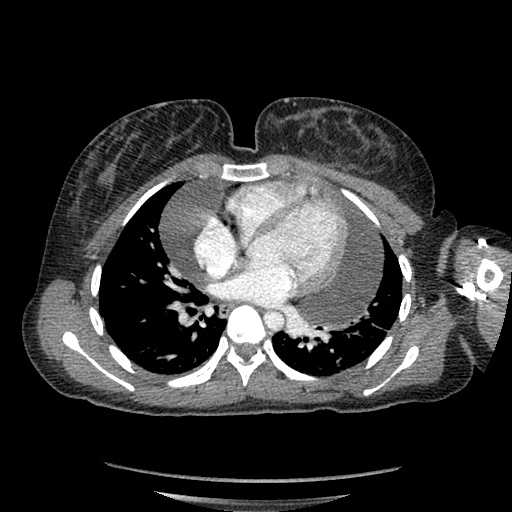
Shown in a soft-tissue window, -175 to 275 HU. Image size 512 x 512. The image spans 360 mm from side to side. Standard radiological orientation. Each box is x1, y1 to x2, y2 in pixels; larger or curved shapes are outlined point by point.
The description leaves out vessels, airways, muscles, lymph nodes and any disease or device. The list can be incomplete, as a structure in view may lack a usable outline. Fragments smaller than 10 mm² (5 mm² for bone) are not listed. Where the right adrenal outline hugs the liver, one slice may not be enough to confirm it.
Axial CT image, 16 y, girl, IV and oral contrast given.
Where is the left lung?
Outline [385, 245, 391, 248, 397, 258, 402, 276, 402, 297, 397, 317, 380, 343, 363, 361, 328, 376, 311, 375, 283, 361, 272, 344, 272, 337, 277, 332, 283, 332, 294, 339, 299, 338, 303, 346, 311, 349, 319, 342, 326, 342, 331, 332, 356, 323, 368, 313, 368, 306, 381, 279].
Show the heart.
Outline [286, 178, 315, 183, 329, 190, 341, 202, 348, 228, 335, 276, 312, 293, 282, 302, 253, 302, 221, 292, 202, 271, 194, 250, 196, 233, 204, 213, 228, 188].
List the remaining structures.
Right breast: outline [188, 99, 211, 100, 225, 109, 232, 128, 231, 147, 222, 152, 188, 156, 158, 172, 110, 213, 85, 248, 73, 252, 67, 250, 57, 234, 56, 211, 70, 170, 85, 147, 103, 129, 134, 110]
Right lung: outline [176, 183, 178, 187, 165, 202, 156, 226, 147, 227, 152, 233, 156, 231, 165, 255, 165, 260, 157, 261, 156, 265, 165, 269, 161, 282, 174, 293, 182, 297, 196, 291, 206, 301, 197, 304, 173, 299, 163, 309, 166, 313, 169, 310, 176, 313, 180, 332, 194, 326, 205, 329, 207, 319, 212, 317, 224, 325, 215, 348, 209, 353, 206, 349, 200, 359, 194, 357, 189, 366, 180, 364, 170, 368, 161, 364, 153, 370, 130, 357, 108, 331, 100, 312, 100, 282, 104, 266, 133, 216, 157, 192] with a hole [193, 328, 198, 331, 198, 338, 192, 343, 189, 334] with a hole [169, 352, 178, 356, 166, 364, 154, 359, 158, 354]
Esophagus: x1=219 y1=301 x2=233 y2=316
Spinal canal: outline [243, 343, 250, 343, 254, 345, 255, 352, 252, 356, 248, 358, 243, 358, 237, 354, 236, 347, 239, 344]
Left breast: outline [286, 97, 327, 98, 352, 103, 379, 114, 402, 130, 416, 145, 430, 171, 434, 187, 431, 214, 427, 217, 422, 215, 387, 187, 364, 177, 302, 157, 259, 153, 255, 143, 258, 117, 267, 105]
Bones: outline [66, 331, 70, 331, 77, 338, 79, 346, 83, 351, 102, 368, 107, 372, 127, 382, 134, 389, 131, 391, 109, 378, 84, 355, 68, 347, 62, 340, 64, 332]; outline [90, 308, 93, 308, 97, 312, 102, 321, 102, 333, 100, 335, 94, 329, 91, 322, 89, 315]; outline [97, 266, 100, 267, 101, 272, 97, 292, 95, 295, 93, 295, 91, 292, 91, 278]; outline [112, 345, 116, 347, 128, 359, 130, 367, 133, 372, 130, 372, 123, 368, 113, 358, 109, 351, 109, 347]; outline [162, 182, 165, 183, 150, 195, 124, 223, 123, 221, 128, 212, 138, 200, 148, 190]; outline [223, 336, 226, 339, 228, 346, 207, 380, 199, 384, 181, 387, 174, 387, 170, 385, 169, 383, 171, 380, 193, 373, 204, 366, 215, 353, 220, 343, 220, 339]; outline [263, 162, 269, 174, 266, 177, 260, 179, 250, 181, 239, 181, 225, 179, 221, 176, 223, 172, 223, 166, 225, 164, 241, 166, 259, 164]; outline [241, 306, 248, 306, 251, 308, 257, 314, 263, 326, 265, 335, 257, 343, 238, 343, 233, 340, 227, 333, 228, 319, 232, 312]; outline [232, 347, 235, 353, 242, 359, 244, 365, 252, 363, 250, 359, 259, 349, 265, 356, 265, 360, 258, 365, 250, 374, 245, 385, 242, 383, 241, 376, 237, 369, 227, 359, 227, 355, 229, 353, 230, 348]; outline [266, 340, 270, 341, 274, 353, 287, 366, 297, 372, 311, 377, 312, 379, 298, 380, 290, 378, 283, 371, 278, 369, 274, 365, 263, 347]; outline [342, 190, 346, 190, 352, 193, 367, 206, 377, 218, 378, 224, 372, 221, 356, 204, 346, 197]; outline [413, 345, 418, 348, 418, 355, 412, 363, 406, 368, 401, 369, 391, 376, 383, 385, 376, 390, 367, 395, 364, 395, 364, 390, 378, 386, 391, 376, 403, 361, 406, 352]; outline [387, 337, 392, 338, 388, 349, 373, 365, 368, 368, 366, 367, 370, 356]; outline [401, 255, 403, 255, 406, 258, 411, 269, 412, 273, 408, 281, 406, 280, 399, 263, 399, 257]; outline [406, 294, 408, 294, 411, 299, 410, 307, 405, 319, 401, 321, 399, 317, 399, 311, 402, 300]; outline [484, 258, 491, 260, 499, 267, 504, 275, 497, 287, 491, 287, 485, 292, 483, 290, 480, 292, 480, 288, 477, 284, 477, 274, 479, 265, 481, 263, 480, 261]
Skin surface: outline [294, 96, 341, 100, 388, 119, 414, 142, 423, 155, 433, 178, 435, 200, 440, 209, 462, 224, 485, 226, 510, 236, 510, 296, 486, 363, 462, 388, 442, 399, 400, 403, 357, 413, 320, 409, 253, 415, 147, 415, 102, 407, 54, 389, 28, 357, 22, 336, 22, 319, 36, 287, 58, 195, 81, 151, 104, 128, 130, 112, 151, 104, 191, 98, 211, 100, 220, 105, 229, 117, 235, 139, 241, 144, 248, 144, 262, 111, 276, 100]